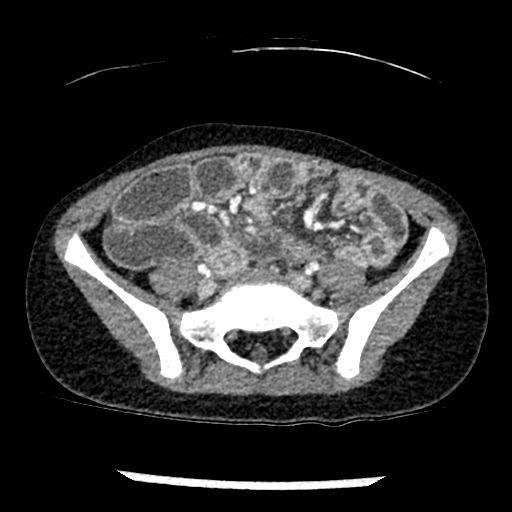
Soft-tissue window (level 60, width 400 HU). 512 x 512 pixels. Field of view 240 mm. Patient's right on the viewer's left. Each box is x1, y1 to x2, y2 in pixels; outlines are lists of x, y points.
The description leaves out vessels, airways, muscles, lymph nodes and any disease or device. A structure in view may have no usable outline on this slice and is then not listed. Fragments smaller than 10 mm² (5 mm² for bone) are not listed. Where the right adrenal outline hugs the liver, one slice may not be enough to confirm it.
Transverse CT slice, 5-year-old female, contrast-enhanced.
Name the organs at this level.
Small intestine and large intestine.
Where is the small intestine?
Outline [241, 153, 266, 154, 331, 169, 329, 174, 313, 177, 297, 186, 291, 194, 270, 200, 273, 224, 281, 222, 280, 215, 284, 210, 289, 209, 295, 215, 289, 228, 295, 240, 280, 259, 272, 262, 252, 260, 238, 273, 220, 278, 202, 257, 157, 264, 146, 269, 125, 268, 109, 257, 103, 246, 103, 231, 110, 223, 115, 199, 135, 179, 161, 166, 194, 164, 213, 156, 231, 157]; outline [341, 171, 353, 172, 368, 179, 389, 194, 405, 211, 408, 222, 406, 239, 394, 257, 383, 267, 364, 267, 333, 254, 341, 245, 358, 246, 371, 225, 366, 208, 347, 216, 332, 213, 331, 203, 338, 184, 338, 173].
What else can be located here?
Large intestine: outline [299, 240, 323, 250, 326, 253, 326, 256, 322, 259, 309, 259, 301, 263, 290, 262, 286, 258, 287, 251, 295, 242]
Skeleton: outline [74, 234, 77, 235, 94, 263, 108, 278, 125, 292, 163, 313, 167, 319, 169, 334, 181, 364, 181, 371, 177, 376, 171, 378, 160, 373, 158, 351, 135, 312, 112, 289, 64, 258, 67, 244]; outline [246, 284, 286, 288, 315, 306, 335, 312, 337, 327, 320, 346, 306, 346, 297, 358, 267, 368, 264, 366, 286, 354, 296, 342, 299, 336, 294, 329, 282, 326, 262, 331, 228, 330, 222, 338, 229, 350, 255, 363, 259, 367, 258, 372, 226, 361, 213, 350, 195, 345, 181, 333, 183, 314, 208, 308, 234, 286]; outline [433, 227, 444, 235, 448, 253, 410, 281, 381, 311, 362, 348, 358, 373, 350, 378, 344, 377, 337, 370, 336, 364, 348, 336, 350, 319, 360, 308, 384, 296, 400, 282, 416, 262]
Outer skin contour: outline [202, 123, 269, 125, 325, 134, 435, 184, 458, 203, 471, 222, 483, 253, 488, 316, 475, 361, 449, 394, 421, 411, 390, 419, 338, 425, 237, 425, 166, 419, 109, 409, 72, 393, 52, 376, 32, 340, 25, 302, 28, 264, 42, 223, 67, 194, 137, 149, 169, 132]